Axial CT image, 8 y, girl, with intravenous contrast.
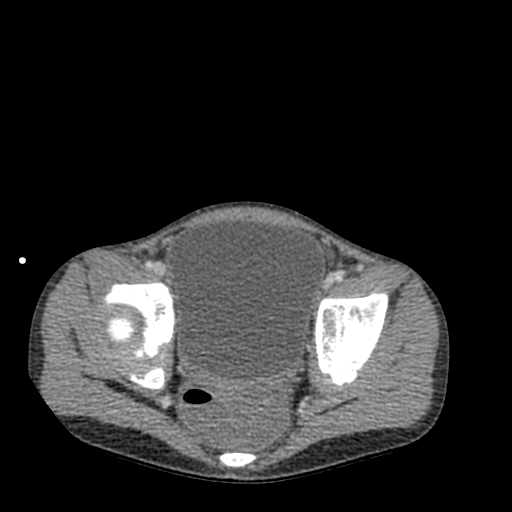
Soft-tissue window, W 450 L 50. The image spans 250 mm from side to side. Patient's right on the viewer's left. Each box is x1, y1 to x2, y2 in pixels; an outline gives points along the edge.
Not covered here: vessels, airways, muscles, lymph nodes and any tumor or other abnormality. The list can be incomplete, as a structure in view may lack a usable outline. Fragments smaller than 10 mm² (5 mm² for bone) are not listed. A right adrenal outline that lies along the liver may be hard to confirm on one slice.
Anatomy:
Urinary bladder: outline [234, 217, 259, 218, 300, 230, 312, 236, 322, 250, 325, 271, 311, 311, 301, 363, 297, 372, 289, 377, 229, 383, 186, 364, 178, 355, 177, 311, 167, 263, 168, 246, 177, 235, 205, 222]
Rectum: outline [193, 378, 236, 387, 293, 385, 296, 393, 287, 430, 271, 444, 257, 450, 219, 449, 198, 441, 183, 426, 174, 405, 181, 384]
Right proximal femur: x1=106 y1=316 x2=135 y2=344
Other bones: outline [151, 283, 163, 284, 171, 295, 174, 319, 172, 335, 169, 341, 163, 342, 157, 347, 157, 353, 153, 356, 150, 357, 144, 352, 140, 357, 137, 357, 135, 353, 144, 348, 145, 338, 143, 333, 148, 326, 147, 318, 134, 305, 122, 302, 108, 302, 106, 297, 115, 284]; outline [156, 367, 161, 368, 164, 373, 164, 381, 161, 387, 145, 387, 131, 379, 131, 374, 138, 379, 143, 379, 148, 372]; x1=220 y1=452 x2=254 y2=466; outline [373, 293, 382, 293, 387, 297, 384, 321, 377, 341, 370, 356, 355, 371, 356, 375, 352, 381, 340, 385, 332, 383, 331, 376, 322, 372, 319, 367, 316, 350, 315, 331, 320, 304, 325, 299, 365, 297]
Skin surface: outline [233, 201, 265, 202, 299, 212, 356, 244, 405, 264, 426, 282, 445, 317, 449, 366, 440, 413, 425, 434, 395, 451, 334, 469, 274, 482, 229, 483, 177, 475, 103, 453, 77, 438, 54, 413, 30, 373, 28, 340, 36, 304, 55, 271, 72, 257, 91, 248, 138, 238, 194, 210]